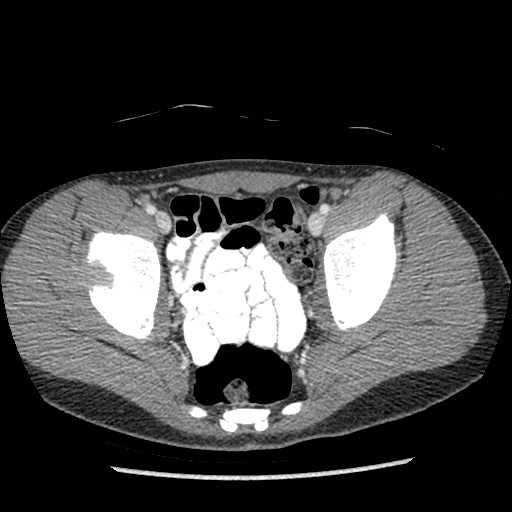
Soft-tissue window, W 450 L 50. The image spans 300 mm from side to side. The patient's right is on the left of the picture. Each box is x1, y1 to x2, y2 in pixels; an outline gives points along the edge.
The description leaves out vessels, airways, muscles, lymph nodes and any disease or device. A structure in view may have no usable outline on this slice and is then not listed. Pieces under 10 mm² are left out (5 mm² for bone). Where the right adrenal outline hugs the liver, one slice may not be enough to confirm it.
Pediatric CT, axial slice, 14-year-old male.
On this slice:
Small intestine: outline [178, 193, 265, 198, 264, 209, 253, 221, 261, 235, 260, 244, 278, 264, 285, 278, 296, 287, 306, 319, 303, 334, 293, 350, 284, 352, 247, 339, 238, 343, 222, 340, 207, 362, 194, 362, 183, 337, 187, 312, 172, 290, 166, 259, 166, 245, 173, 232, 168, 199]. The large intestine is at outline [310, 185, 321, 186, 321, 200, 314, 207, 300, 205, 298, 212, 307, 234, 316, 245, 316, 269, 311, 281, 300, 284, 286, 276, 280, 261, 269, 251, 259, 223, 277, 195, 291, 195, 300, 188]. Rectum at outline [224, 343, 233, 343, 238, 347, 249, 343, 280, 354, 294, 375, 291, 395, 274, 405, 199, 405, 192, 395, 194, 371, 208, 365]. Bones: outline [99, 232, 134, 235, 150, 241, 156, 249, 160, 266, 159, 286, 153, 326, 145, 337, 138, 338, 117, 330, 91, 302, 92, 286, 111, 289, 114, 281, 114, 275, 98, 259, 92, 262, 87, 257, 90, 243]; x1=190 y1=407 x2=205 y2=417; x1=220 y1=408 x2=269 y2=432; x1=282 y1=403 x2=301 y2=414; outline [381, 214, 393, 225, 396, 260, 390, 286, 378, 309, 367, 321, 341, 329, 333, 318, 325, 286, 326, 247, 341, 234, 365, 227]. The skin surface is at outline [228, 158, 386, 166, 425, 182, 458, 203, 481, 227, 510, 272, 510, 298, 495, 344, 479, 377, 450, 398, 402, 419, 348, 435, 313, 439, 280, 449, 238, 453, 183, 449, 137, 439, 93, 425, 51, 405, 24, 364, 1, 299, 1, 226, 34, 197, 76, 178].